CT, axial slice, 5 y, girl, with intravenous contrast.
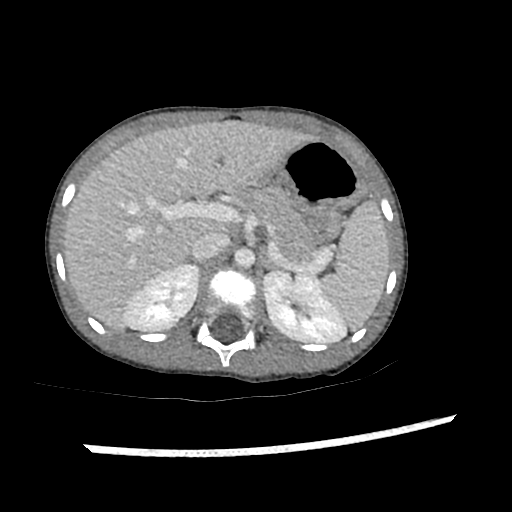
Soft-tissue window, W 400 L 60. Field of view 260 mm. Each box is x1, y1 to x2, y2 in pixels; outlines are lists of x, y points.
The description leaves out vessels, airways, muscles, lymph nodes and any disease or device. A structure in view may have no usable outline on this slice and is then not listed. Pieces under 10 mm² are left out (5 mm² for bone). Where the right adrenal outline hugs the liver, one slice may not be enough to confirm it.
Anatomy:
Spinal canal: outline [228, 311, 235, 313, 243, 320, 245, 323, 245, 330, 243, 335, 239, 339, 230, 342, 225, 342, 214, 336, 210, 329, 210, 326, 212, 321, 217, 316]. Liver at outline [219, 120, 289, 128, 317, 137, 287, 151, 244, 190, 194, 194, 165, 204, 148, 195, 145, 202, 157, 209, 163, 219, 216, 218, 231, 222, 235, 231, 229, 234, 210, 232, 197, 238, 184, 262, 163, 269, 130, 293, 122, 310, 123, 328, 114, 330, 108, 327, 82, 305, 66, 270, 65, 223, 80, 184, 103, 158, 135, 138, 163, 129]. The spleen is at outline [368, 199, 375, 200, 381, 211, 388, 241, 389, 263, 375, 309, 360, 328, 351, 331, 324, 290, 320, 278, 334, 272, 344, 228, 355, 207]. The stomach is at outline [314, 140, 327, 142, 345, 154, 367, 185, 367, 196, 340, 214, 338, 235, 324, 244, 314, 240, 307, 223, 282, 187, 260, 186, 257, 182, 292, 149]. The pancreas is at outline [270, 186, 278, 186, 285, 192, 301, 216, 316, 245, 313, 255, 306, 262, 292, 261, 281, 253, 275, 242, 274, 227, 256, 209, 253, 203, 254, 191, 257, 188]. Right kidney at outline [183, 264, 194, 264, 199, 273, 197, 296, 187, 313, 174, 325, 161, 332, 141, 331, 126, 325, 123, 315, 130, 296, 158, 274]. Left kidney at outline [275, 269, 306, 272, 315, 276, 344, 321, 346, 334, 330, 343, 307, 343, 282, 333, 270, 320, 262, 284, 266, 273]. The bones are at x1=56 y1=254 x2=65 y2=279; x1=62 y1=184 x2=74 y2=205; x1=88 y1=318 x2=104 y2=333; x1=141 y1=333 x2=165 y2=342; outline [204, 323, 207, 326, 209, 335, 225, 346, 244, 339, 247, 334, 251, 331, 253, 333, 254, 346, 252, 348, 249, 347, 247, 349, 239, 349, 235, 351, 230, 356, 228, 360, 228, 365, 225, 366, 222, 364, 219, 354, 214, 349, 204, 345, 197, 339, 199, 330]; outline [220, 272, 234, 272, 245, 277, 254, 285, 255, 293, 246, 304, 248, 307, 247, 310, 249, 315, 246, 316, 236, 304, 231, 302, 226, 303, 219, 296, 216, 296, 213, 289, 210, 287, 210, 284, 214, 276]; x1=302 y1=344 x2=326 y2=351; x1=352 y1=329 x2=365 y2=341; x1=381 y1=200 x2=392 y2=220; x1=386 y1=271 x2=395 y2=293. The skin surface is at outline [173, 106, 284, 106, 307, 110, 344, 126, 379, 162, 401, 207, 407, 237, 407, 273, 401, 298, 387, 329, 376, 344, 350, 367, 325, 377, 267, 383, 161, 373, 100, 353, 69, 325, 54, 295, 45, 254, 46, 223, 58, 184, 73, 160, 109, 128, 135, 114].